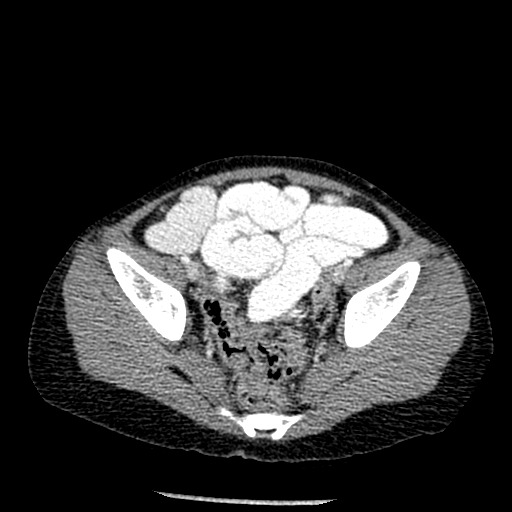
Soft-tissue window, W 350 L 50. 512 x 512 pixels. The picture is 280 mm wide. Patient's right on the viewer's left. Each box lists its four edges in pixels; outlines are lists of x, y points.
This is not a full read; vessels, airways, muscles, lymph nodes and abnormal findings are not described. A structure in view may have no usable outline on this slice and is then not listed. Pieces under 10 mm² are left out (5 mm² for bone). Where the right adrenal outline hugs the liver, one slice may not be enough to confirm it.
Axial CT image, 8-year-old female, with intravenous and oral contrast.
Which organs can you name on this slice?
Small bowel, large bowel and rectum.
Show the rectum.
Outline (249, 335) (283, 336) (298, 346) (303, 364) (302, 377) (297, 396) (290, 406) (244, 411) (238, 405) (223, 373) (222, 348) (231, 338); area 15.9 cm².
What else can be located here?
- Small bowel: outline (250, 181) (272, 182) (278, 186) (301, 185) (311, 197) (320, 191) (343, 194) (355, 206) (376, 215) (385, 226) (388, 239) (364, 255) (327, 267) (305, 292) (301, 311) (295, 318) (279, 322) (256, 321) (228, 293) (204, 277) (190, 278) (179, 259) (155, 252) (144, 239) (144, 230) (158, 224) (167, 215) (184, 188) (211, 185) (227, 189) (235, 183); area 62.9 cm²
- Large bowel: outline (201, 281) (217, 289) (237, 307) (246, 320) (259, 326) (280, 326) (298, 320) (311, 298) (326, 287) (334, 288) (337, 292) (337, 310) (328, 333) (312, 348) (307, 347) (301, 340) (284, 335) (248, 333) (230, 337) (217, 349) (210, 350) (204, 341) (192, 298) (193, 285); area 13.9 cm²
- Bone: outline (111, 248) (124, 252) (149, 274) (180, 293) (184, 301) (186, 319) (184, 330) (178, 339) (171, 340) (159, 333) (126, 295) (110, 266) (107, 253); left=221, top=408, right=234, bottom=419; outline (255, 414) (300, 417) (279, 438) (274, 439) (271, 435) (276, 431) (277, 429) (275, 427) (269, 429) (260, 429) (255, 427) (253, 429) (255, 434) (251, 436) (248, 435) (244, 431) (243, 427) (238, 423) (239, 420) (242, 421) (249, 415); outline (406, 262) (416, 262) (419, 265) (419, 271) (414, 286) (402, 307) (368, 343) (359, 347) (349, 346) (345, 342) (344, 336) (345, 311) (348, 302) (359, 291) (382, 280)
- Body surface (skin): outline (238, 155) (298, 156) (344, 168) (386, 192) (453, 248) (483, 297) (491, 325) (492, 347) (471, 393) (443, 428) (385, 449) (344, 459) (265, 463) (150, 445) (62, 411) (43, 397) (28, 367) (30, 328) (44, 286) (73, 241) (95, 221) (180, 172) (211, 160)